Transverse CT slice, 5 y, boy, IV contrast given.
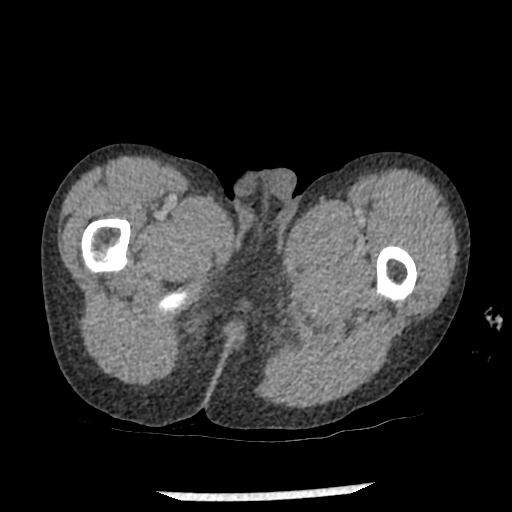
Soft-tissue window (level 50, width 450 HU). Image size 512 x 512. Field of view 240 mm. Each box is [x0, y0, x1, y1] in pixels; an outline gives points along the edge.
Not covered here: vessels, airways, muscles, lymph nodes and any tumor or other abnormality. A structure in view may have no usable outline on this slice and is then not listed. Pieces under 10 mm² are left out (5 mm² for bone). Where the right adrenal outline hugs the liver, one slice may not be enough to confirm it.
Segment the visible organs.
| Structure | Location |
|---|---|
| Right proximal femur | [82, 219, 129, 271] |
| Gonads (testes) | [235, 173, 256, 195]; [267, 169, 295, 198] |
| Left proximal femur | [377, 246, 415, 298] |
| Other bones | [160, 293, 185, 309] |
| Skin surface | outline 120,143 144,144 197,162 226,182 256,170 276,169 277,166 292,169 301,181 310,181 358,157 385,151 413,154 431,162 456,188 465,208 470,237 463,291 443,337 426,360 387,395 338,421 314,429 237,430 201,418 154,427 124,421 95,408 69,384 54,354 42,288 42,233 50,203 72,168 92,152 |